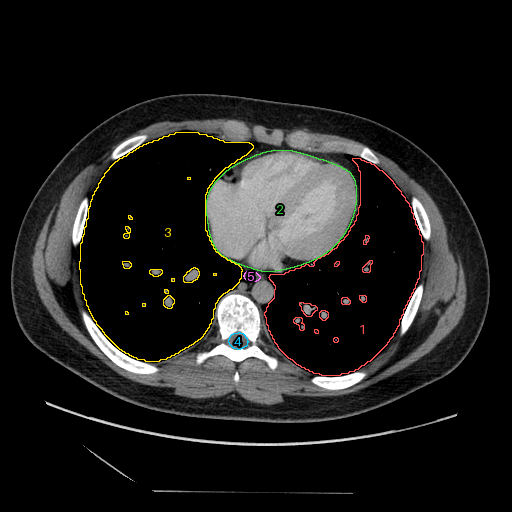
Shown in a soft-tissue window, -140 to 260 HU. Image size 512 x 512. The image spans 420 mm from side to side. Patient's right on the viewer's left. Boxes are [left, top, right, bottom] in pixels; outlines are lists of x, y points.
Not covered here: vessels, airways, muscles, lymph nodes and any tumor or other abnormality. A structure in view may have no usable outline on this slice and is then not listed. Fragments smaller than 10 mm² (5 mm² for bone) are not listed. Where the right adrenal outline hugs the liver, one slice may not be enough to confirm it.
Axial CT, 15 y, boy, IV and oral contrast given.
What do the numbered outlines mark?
1: left lung
2: heart
3: right lung
4: spinal canal
5: esophagus
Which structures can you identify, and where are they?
- Spinal canal: [228, 332, 248, 349]
- Right lung: outline 175,132 198,132 225,142 249,142 253,145 246,155 214,179 205,195 205,229 209,239 217,252 238,264 242,271 239,282 218,299 211,323 200,339 166,359 145,361 119,349 93,319 80,284 80,243 92,195 109,167 139,146 with a hole 123,261 128,261 131,265 125,268 with a hole 194,267 199,272 197,278 185,282 183,277 with a hole 151,269 162,272 154,276 149,272 with a hole 168,295 174,300 170,308 163,304
- Left lung: outline 352,158 370,162 382,170 409,203 423,242 421,270 399,325 387,344 354,371 321,375 296,364 274,342 264,315 275,288 268,277 305,264 312,266 317,258 335,248 348,233 360,204 360,172 with a hole 370,260 370,270 364,272 362,268 with a hole 343,297 350,302 343,304 341,302 with a hole 300,302 314,305 317,309 307,316 with a hole 322,310 328,313 324,320 319,316 with a hole 296,317 302,319 302,330 293,321
- Heart: outline 271,150 300,152 346,169 355,180 356,204 345,233 326,253 294,267 261,271 227,259 217,251 208,230 206,200 212,185 226,170
- Esophagus: [243, 270, 260, 281]
- Bones: outline 84,200 87,201 87,205 82,234 79,241 75,244 72,238 74,222 78,210; outline 84,315 86,315 90,319 103,336 117,350 134,360 154,367 156,370 151,373 136,373 116,364 103,352 95,342 86,326; outline 135,136 146,137 142,142 122,155 118,157 113,156 114,151 121,144; outline 220,344 224,344 232,349 247,349 255,345 268,357 274,359 276,365 272,368 267,361 253,355 246,357 240,361 235,361 220,353 208,356 201,361 198,361 199,356 210,352; [217, 294, 259, 341]; [234, 373, 238, 380]; [313, 373, 363, 389]; [361, 148, 378, 163]; outline 420,286 422,291 419,304 410,324 403,332 402,319 414,293; outline 414,199 420,202 427,216 429,222 429,236 427,238 422,233 414,214 414,208 412,204
- Skin surface: outline 175,94 223,94 346,112 393,130 431,157 451,180 469,209 487,257 487,310 479,334 463,360 438,381 362,415 326,423 275,425 193,419 136,407 77,377 33,345 16,318 10,286 16,239 30,203 56,165 91,130 126,108